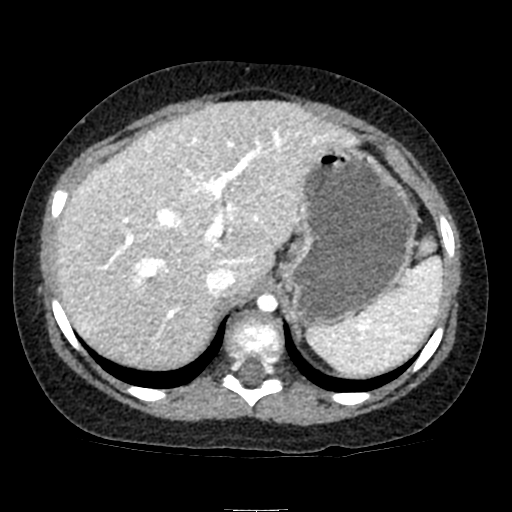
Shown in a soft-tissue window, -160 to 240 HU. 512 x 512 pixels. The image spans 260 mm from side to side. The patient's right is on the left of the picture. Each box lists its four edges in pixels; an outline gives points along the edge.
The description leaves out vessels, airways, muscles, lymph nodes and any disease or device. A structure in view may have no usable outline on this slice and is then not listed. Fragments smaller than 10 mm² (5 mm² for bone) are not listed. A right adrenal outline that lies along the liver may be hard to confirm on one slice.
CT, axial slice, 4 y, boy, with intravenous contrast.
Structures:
Liver: outline (242, 101) (293, 104) (346, 129) (359, 142) (350, 146) (322, 148) (304, 162) (298, 175) (297, 214) (289, 238) (274, 252) (272, 267) (256, 283) (247, 289) (225, 294) (218, 300) (211, 332) (196, 355) (167, 368) (135, 367) (104, 355) (75, 329) (60, 297) (57, 240) (71, 198) (92, 172) (152, 130) (208, 106)
Right lung: outline (221, 327) (221, 344) (209, 362) (192, 379) (172, 387) (146, 387) (144, 385) (129, 383) (107, 371) (96, 359) (99, 357) (121, 368) (136, 370) (138, 372) (173, 372) (197, 360) (213, 342)
Vertebral canal: outline (247, 359) (257, 360) (263, 367) (263, 377) (256, 383) (247, 383) (243, 381) (240, 377) (240, 365)
Left lung: outline (287, 338) (291, 341) (296, 352) (307, 364) (320, 374) (328, 376) (330, 378) (337, 378) (340, 380) (370, 380) (393, 372) (400, 367) (403, 367) (403, 369) (396, 377) (372, 389) (366, 389) (364, 391) (335, 391) (333, 389) (327, 389) (309, 379) (298, 368) (288, 352) (288, 348) (286, 346)
Stomach: outline (342, 147) (368, 154) (406, 194) (414, 213) (413, 244) (403, 271) (388, 292) (337, 320) (306, 325) (294, 310) (289, 282) (290, 270) (305, 240) (299, 199) (300, 177) (313, 155)
Left adrenal: left=289, top=310, right=300, bottom=341
Spleen: outline (426, 232) (432, 234) (436, 244) (429, 255) (438, 256) (442, 267) (439, 304) (426, 333) (406, 357) (386, 369) (362, 375) (339, 371) (308, 343) (306, 330) (353, 318) (392, 292) (407, 270) (429, 257) (414, 256)
Bone: left=52, top=190, right=67, bottom=217; outline (55, 300) (64, 311) (77, 342) (77, 347) (75, 347) (69, 341) (55, 318) (52, 305); left=128, top=387, right=164, bottom=401; outline (228, 375) (234, 377) (244, 389) (258, 389) (262, 386) (265, 381) (274, 379) (280, 383) (281, 389) (275, 393) (269, 393) (262, 396) (252, 405) (250, 405) (237, 392) (227, 388) (223, 384) (224, 378); outline (252, 326) (268, 326) (272, 329) (275, 332) (277, 348) (273, 349) (273, 344) (271, 343) (260, 351) (255, 351) (252, 349) (249, 351) (245, 350) (245, 347) (238, 341) (238, 335) (244, 330) (244, 328); left=333, top=393, right=368, bottom=405; outline (439, 328) (441, 329) (442, 333) (437, 347) (432, 354) (415, 370) (415, 363) (424, 347); left=440, top=217, right=454, bottom=255
Body surface (skin): outline (208, 60) (309, 66) (361, 82) (411, 113) (432, 136) (451, 166) (469, 202) (483, 245) (488, 289) (485, 332) (473, 371) (458, 397) (444, 413) (417, 433) (378, 445) (329, 449) (304, 456) (126, 443) (97, 437) (77, 427) (54, 406) (36, 379) (20, 340) (12, 288) (17, 227) (36, 175) (72, 127) (110, 94) (157, 70)